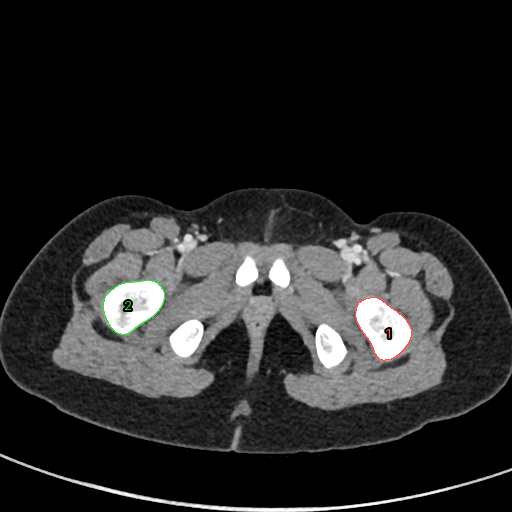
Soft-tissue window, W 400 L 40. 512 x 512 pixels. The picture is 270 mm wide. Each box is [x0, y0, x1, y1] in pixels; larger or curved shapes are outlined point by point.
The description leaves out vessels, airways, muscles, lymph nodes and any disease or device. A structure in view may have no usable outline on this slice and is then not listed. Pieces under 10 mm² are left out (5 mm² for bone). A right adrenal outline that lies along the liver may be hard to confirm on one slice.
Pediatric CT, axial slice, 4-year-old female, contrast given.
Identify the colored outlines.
1: left proximal femur
2: right proximal femur
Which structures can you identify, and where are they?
| Organ or tissue | Where |
|---|---|
| Rectum | [251, 319, 263, 330] |
| Right proximal femur | [103, 280, 164, 334] |
| Left proximal femur | [355, 297, 411, 360] |
| Other bones | [170, 319, 203, 356]; [236, 257, 257, 286]; [269, 259, 289, 287]; [315, 324, 346, 367] |
| Skin surface | outline 245,188 310,191 360,220 396,211 420,212 453,226 478,251 510,296 510,383 472,411 429,425 386,445 312,455 248,456 163,447 102,431 67,417 20,388 1,371 1,303 37,252 71,219 92,205 116,196 142,195 180,208 194,208 |